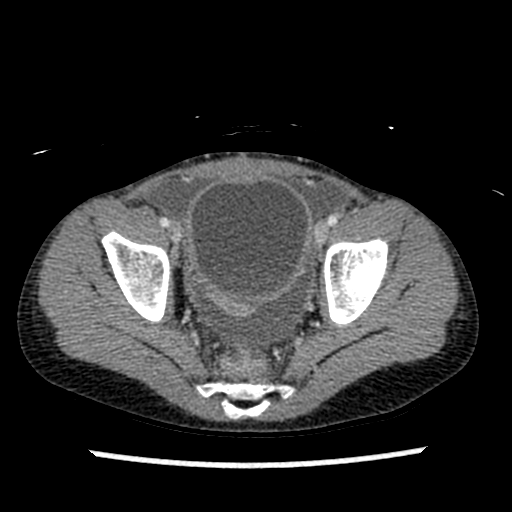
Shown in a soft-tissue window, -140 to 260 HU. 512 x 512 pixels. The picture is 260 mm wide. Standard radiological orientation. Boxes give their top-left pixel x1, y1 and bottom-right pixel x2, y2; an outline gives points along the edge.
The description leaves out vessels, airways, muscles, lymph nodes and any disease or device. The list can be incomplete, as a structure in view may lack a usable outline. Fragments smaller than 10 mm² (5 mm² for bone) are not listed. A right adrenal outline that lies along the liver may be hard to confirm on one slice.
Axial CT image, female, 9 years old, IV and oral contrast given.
Anatomy:
| Label | Position |
|---|---|
| Bladder | outline [252, 174, 274, 176, 297, 189, 307, 201, 312, 215, 309, 243, 295, 279, 282, 294, 260, 302, 223, 297, 205, 288, 190, 265, 185, 231, 186, 213, 198, 192, 222, 178] |
| Rectum | x1=219 y1=344 x2=268 y2=381 |
| Bone | outline [112, 231, 137, 244, 156, 246, 165, 252, 169, 263, 168, 288, 164, 313, 158, 321, 142, 316, 128, 302, 117, 282, 102, 243, 104, 236]; outline [216, 383, 220, 383, 223, 385, 259, 384, 265, 386, 273, 386, 274, 388, 270, 391, 266, 391, 255, 398, 251, 393, 248, 393, 246, 391, 243, 391, 235, 396, 224, 391, 215, 391, 208, 396, 204, 396, 200, 393, 197, 388, 198, 386, 202, 387, 205, 384]; outline [225, 400, 236, 408, 242, 410, 247, 410, 257, 406, 265, 400, 269, 404, 258, 415, 244, 414, 238, 417, 231, 417, 226, 413, 222, 404, 222, 402]; x1=278 y1=386 x2=293 y2=397; outline [375, 239, 387, 245, 386, 266, 379, 286, 366, 308, 355, 319, 346, 324, 338, 324, 329, 316, 324, 277, 327, 251, 340, 242, 361, 243] |
| Body surface (skin) | outline [224, 151, 272, 152, 308, 158, 370, 188, 396, 196, 430, 218, 457, 250, 475, 295, 477, 339, 465, 365, 442, 384, 394, 411, 317, 429, 281, 433, 229, 433, 170, 425, 87, 399, 40, 376, 20, 345, 17, 316, 24, 280, 51, 230, 72, 209, 93, 196, 129, 184, 186, 158] |